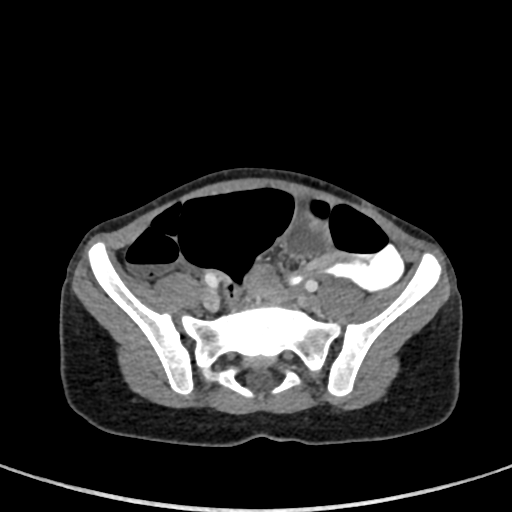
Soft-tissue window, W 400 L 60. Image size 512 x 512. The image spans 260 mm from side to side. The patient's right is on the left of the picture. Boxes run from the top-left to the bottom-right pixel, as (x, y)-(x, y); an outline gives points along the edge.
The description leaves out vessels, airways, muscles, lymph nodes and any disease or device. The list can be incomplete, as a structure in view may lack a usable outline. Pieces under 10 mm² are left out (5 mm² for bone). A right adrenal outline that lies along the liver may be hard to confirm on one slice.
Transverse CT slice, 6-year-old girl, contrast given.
Structures:
| Structure | Location |
|---|---|
| Small intestine | outline (301, 195) (346, 202) (375, 219) (403, 260) (399, 278) (384, 289) (368, 291) (343, 277) (317, 274) (306, 278) (289, 302) (269, 301) (251, 295) (246, 282) (259, 264) (264, 262) (281, 269) (294, 269) (314, 257) (294, 258) (282, 245) (294, 222) |
| Large intestine | outline (256, 186) (289, 190) (295, 197) (295, 211) (288, 229) (259, 258) (241, 285) (194, 265) (188, 270) (178, 269) (152, 279) (136, 276) (127, 269) (124, 263) (126, 248) (163, 208) (177, 200) (181, 200) (182, 207) (189, 198) (197, 195) |
| Rectum | (223, 282)-(238, 307) |
| Bones | outline (98, 243) (104, 246) (111, 265) (128, 290) (152, 311) (167, 314) (170, 317) (189, 357) (192, 382) (189, 392) (181, 393) (173, 389) (146, 335) (98, 282) (89, 258) (90, 249); outline (256, 308) (296, 310) (315, 321) (335, 324) (339, 332) (329, 342) (321, 366) (311, 369) (291, 349) (274, 355) (245, 355) (226, 351) (209, 365) (206, 374) (196, 360) (197, 342) (186, 331) (182, 319) (189, 316) (212, 321); (218, 370)-(250, 396); (275, 373)-(298, 392); outline (426, 254) (433, 256) (439, 264) (440, 272) (437, 281) (415, 303) (390, 322) (372, 342) (357, 370) (350, 391) (344, 395) (333, 394) (328, 388) (330, 371) (342, 349) (347, 327) (350, 324) (367, 322) (389, 307) (410, 282) |
| Skin surface | outline (234, 168) (285, 170) (324, 180) (416, 226) (440, 245) (455, 273) (463, 315) (459, 394) (446, 419) (419, 433) (375, 442) (315, 446) (257, 439) (234, 447) (210, 448) (113, 435) (94, 427) (72, 409) (60, 378) (58, 320) (62, 284) (80, 241) (102, 222) (148, 204) (198, 178) |